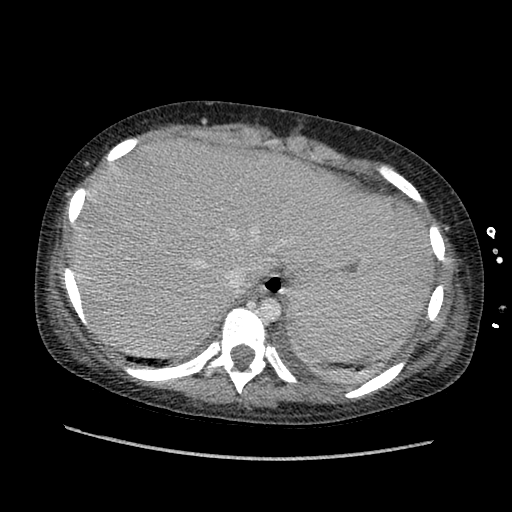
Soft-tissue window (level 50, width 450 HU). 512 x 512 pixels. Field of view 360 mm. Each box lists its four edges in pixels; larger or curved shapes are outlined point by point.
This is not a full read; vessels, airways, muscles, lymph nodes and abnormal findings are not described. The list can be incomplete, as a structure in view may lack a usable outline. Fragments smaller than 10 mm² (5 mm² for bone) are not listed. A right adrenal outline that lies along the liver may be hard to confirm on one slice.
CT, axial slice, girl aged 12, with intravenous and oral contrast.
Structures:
The spinal canal is at outline (239, 344) (245, 344) (254, 351) (254, 357) (252, 361) (245, 367) (239, 367) (236, 365) (230, 355) (231, 349). The esophagus is at outline (272, 273) (282, 274) (287, 278) (288, 287) (282, 293) (270, 295) (260, 290) (259, 284) (262, 278); 2.7 cm². Liver: outline (162, 140) (190, 140) (289, 156) (311, 164) (349, 186) (384, 196) (394, 206) (393, 251) (376, 273) (361, 279) (298, 277) (283, 268) (272, 268) (230, 302) (206, 335) (187, 351) (161, 357) (117, 351) (97, 335) (84, 307) (74, 266) (76, 231) (88, 196) (102, 176) (132, 151); 229.5 cm². The spleen is at outline (400, 207) (411, 209) (418, 217) (432, 254) (430, 284) (420, 310) (398, 337) (362, 361) (337, 363) (316, 356) (303, 345) (288, 315) (291, 292) (300, 284) (313, 280) (362, 281) (375, 276) (396, 251) (394, 217); 57.9 cm². Bones at outline (66, 269) (69, 269) (74, 274) (74, 279) (79, 293) (85, 322) (81, 319) (70, 300) (64, 279) (64, 273); outline (79, 189) (83, 189) (86, 192) (86, 194) (84, 196) (83, 205) (77, 217) (72, 222) (70, 221) (68, 214) (69, 203) (73, 195); outline (134, 139) (136, 140) (136, 143) (127, 153) (112, 161) (108, 160) (107, 158) (109, 153) (118, 144) (126, 140); outline (214, 342) (217, 342) (220, 348) (217, 352) (209, 358) (198, 371) (188, 375) (177, 378) (170, 378) (168, 380) (154, 381) (137, 378) (127, 371) (129, 368) (162, 369) (167, 367) (174, 367) (197, 357); outline (236, 308) (254, 312) (261, 319) (264, 330) (263, 345) (275, 349) (281, 362) (295, 381) (289, 382) (281, 378) (265, 355) (262, 358) (265, 365) (261, 371) (244, 384) (240, 393) (222, 365) (208, 367) (222, 353) (221, 342) (225, 319) with a hole (242, 340) (248, 341) (253, 347) (253, 356) (250, 360) (253, 369) (248, 376) (244, 377) (233, 367) (233, 360) (229, 355) (230, 348); outline (400, 363) (402, 363) (403, 365) (399, 372) (391, 380) (381, 387) (360, 396) (346, 396) (346, 394) (349, 392) (359, 388) (366, 382); outline (383, 167) (391, 170) (407, 181) (417, 191) (421, 200) (418, 201) (410, 197) (389, 181) (380, 171); outline (438, 286) (441, 286) (443, 291) (442, 304) (437, 315) (431, 320) (428, 316) (427, 309) (430, 298); outline (432, 227) (437, 228) (443, 240) (444, 258) (442, 260) (437, 257) (431, 246) (429, 231). The skin surface is at outline (194, 100) (278, 108) (359, 126) (412, 151) (444, 178) (469, 216) (483, 261) (483, 305) (477, 338) (467, 366) (455, 381) (437, 393) (405, 405) (344, 421) (323, 425) (261, 425) (185, 415) (122, 397) (78, 377) (50, 354) (36, 321) (34, 276) (42, 219) (60, 175) (90, 140) (113, 124) (157, 106).